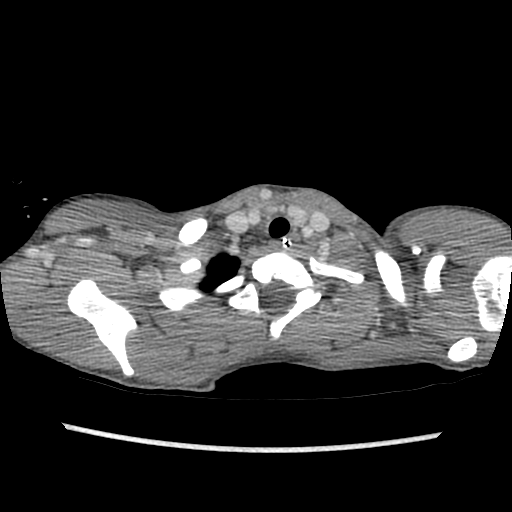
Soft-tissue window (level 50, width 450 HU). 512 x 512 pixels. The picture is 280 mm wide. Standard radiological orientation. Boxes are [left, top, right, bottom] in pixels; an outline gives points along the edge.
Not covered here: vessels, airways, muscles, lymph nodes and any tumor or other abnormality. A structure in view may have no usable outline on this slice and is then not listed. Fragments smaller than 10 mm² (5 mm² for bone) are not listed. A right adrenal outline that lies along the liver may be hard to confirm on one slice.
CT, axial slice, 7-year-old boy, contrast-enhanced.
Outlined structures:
Right lung at outline 221,253 226,253 230,256 235,256 239,260 239,267 237,269 237,272 232,277 220,283 211,293 205,293 200,288 200,284 207,274 206,268 210,260. Vertebral canal: [262, 285, 292, 310]. Esophagus: [278, 237, 295, 250]. The bone is at outline 83,279 90,279 94,282 105,297 124,308 135,321 135,327 126,334 124,342 127,360 133,370 130,375 124,373 115,356 98,338 93,325 84,317 74,313 68,305 68,296 72,288; [160, 287, 199, 311]; [179, 218, 206, 244]; [180, 257, 200, 273]; [217, 276, 243, 292]; [229, 283, 259, 312]; outline 274,252 283,252 302,264 312,280 312,284 307,287 313,290 314,293 320,294 319,300 290,320 276,338 271,334 271,324 288,313 296,303 297,294 304,288 294,287 290,283 273,276 267,283 263,283 254,277 252,274 253,263 259,258; outline 310,257 314,258 318,262 324,262 328,265 357,272 361,274 362,281 358,284 354,284 337,276 315,273 310,266; outline 380,252 387,254 398,265 400,270 399,274 401,286 404,294 404,298 401,300 391,295 380,276 376,263 376,255; [424, 255, 445, 291]; [448, 337, 476, 361]; [472, 256, 511, 331]. The body surface (skin) is at outline 260,184 319,190 374,226 383,226 410,210 435,205 478,208 509,224 510,303 488,359 479,367 465,371 428,364 323,370 272,363 240,369 206,391 191,392 139,389 96,377 28,349 14,335 1,301 1,260 29,237 57,203 81,194 109,193 142,200 165,210 184,210.